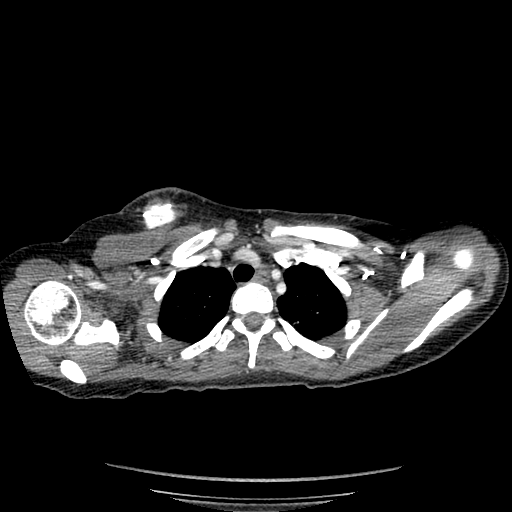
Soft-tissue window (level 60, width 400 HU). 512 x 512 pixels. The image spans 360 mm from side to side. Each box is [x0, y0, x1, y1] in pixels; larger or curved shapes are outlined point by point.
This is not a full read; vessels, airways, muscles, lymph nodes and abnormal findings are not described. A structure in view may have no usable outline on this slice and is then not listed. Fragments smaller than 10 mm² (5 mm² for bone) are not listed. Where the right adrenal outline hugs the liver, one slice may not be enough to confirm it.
Axial CT image, female, 16 years old, IV and oral contrast given.
On this slice:
Spinal canal at [244, 312, 262, 329]. Right lung at outline 199,267 224,268 229,273 235,286 229,296 227,309 199,339 190,341 173,337 160,327 164,297 177,274. Left lung at outline 300,263 322,270 340,292 346,305 347,317 344,325 331,335 320,339 310,339 300,333 279,314 276,305 277,299 286,290 283,273 291,266. The esophagus is at [254, 271, 269, 282]. The right breast is at outline 168,187 193,192 204,197 206,200 200,205 193,207 169,209 142,218 131,218 121,214 121,210 139,196 152,190. The bones are at outline 47,281 60,282 73,292 79,303 83,322 96,327 105,320 112,322 119,335 118,343 115,345 109,342 96,342 78,345 72,335 62,343 51,345 35,337 24,317 24,309 32,292; [60, 360, 85, 383]; [147, 323, 161, 341]; outline 172,271 174,271 175,274 171,282 162,296 159,299 156,299 154,297 154,291 157,284; outline 206,230 213,231 214,233 212,238 205,245 188,255 182,262 177,262 175,259 175,253 177,249 191,237; outline 230,317 234,319 238,317 240,318 246,329 254,333 260,329 266,318 269,318 274,322 273,328 264,334 259,340 255,363 252,367 248,365 250,355 247,337 237,330 232,332 232,339 222,351 212,345 191,358 185,359 182,356 183,350 203,339 223,318 228,319; [232, 282, 273, 314]; outline 281,319 287,322 303,337 320,345 329,347 333,351 332,354 325,358 316,357 295,345 286,351 284,350 273,337 275,332 280,332 284,329 279,321; outline 294,226 320,226 337,228 354,236 359,245 356,247 346,249 338,245 307,239 285,229; outline 327,269 347,282 351,289 351,292 348,295 343,293 330,279 326,273; outline 383,310 386,311 386,314 368,333 354,351 349,356 347,356 346,353 350,345 364,332 378,314; [346, 320, 359, 339]; outline 418,255 421,256 422,260 422,274 419,278 404,285 402,283 404,274 410,267 416,256; outline 463,290 466,290 469,293 469,301 460,310 438,325 418,346 410,350 407,350 406,348 408,345 421,333 435,313 447,301; [457, 247, 473, 265]. The skin surface is at outline 164,187 181,188 240,208 348,214 397,226 438,220 474,222 489,230 505,249 510,259 510,283 492,315 441,357 403,373 352,385 176,389 115,399 78,399 38,384 24,364 10,327 1,296 1,259 24,246 61,240 85,222 114,212 145,192.